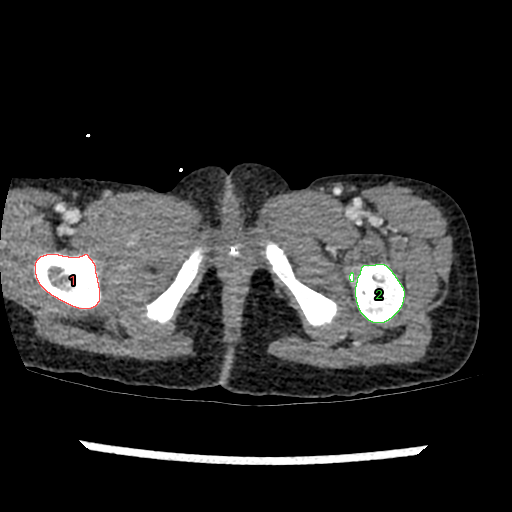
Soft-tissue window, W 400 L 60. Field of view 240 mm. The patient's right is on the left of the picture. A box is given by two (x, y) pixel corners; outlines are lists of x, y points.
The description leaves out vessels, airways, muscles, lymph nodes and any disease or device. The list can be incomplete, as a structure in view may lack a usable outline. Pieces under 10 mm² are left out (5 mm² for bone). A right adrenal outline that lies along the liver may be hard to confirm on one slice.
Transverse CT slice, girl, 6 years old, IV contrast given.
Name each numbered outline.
1: upper right femur
2: upper left femur
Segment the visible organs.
Upper right femur: outline (46, 254) (69, 257) (88, 255) (95, 265) (99, 287) (99, 301) (95, 306) (91, 308) (72, 306) (51, 295) (39, 284) (34, 265) (40, 256). Upper left femur at outline (375, 264) (386, 265) (395, 275) (404, 290) (401, 307) (391, 318) (384, 322) (372, 322) (368, 320) (360, 312) (355, 297) (355, 286) (361, 267) (363, 265). Remaining bones: outline (195, 252) (198, 252) (201, 258) (197, 271) (181, 296) (170, 318) (164, 322) (150, 318) (147, 314) (148, 306) (173, 283) (184, 263); outline (270, 244) (275, 245) (282, 251) (294, 277) (300, 283) (335, 304) (336, 311) (331, 320) (319, 325) (314, 325) (309, 322) (291, 290) (274, 271) (266, 255) (266, 249). The body surface (skin) is at outline (245, 163) (271, 168) (292, 190) (327, 176) (375, 173) (419, 180) (447, 194) (467, 222) (478, 281) (477, 334) (462, 366) (443, 379) (409, 387) (350, 397) (296, 398) (247, 396) (220, 389) (180, 391) (130, 386) (46, 371) (26, 361) (1, 302) (1, 208) (17, 182) (28, 178) (76, 177) (135, 184) (166, 193) (186, 175) (200, 168).